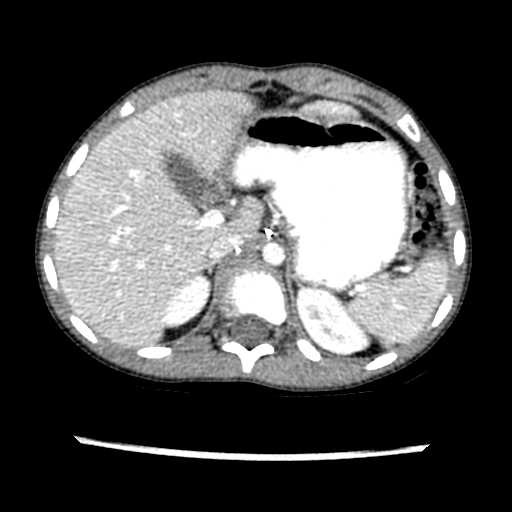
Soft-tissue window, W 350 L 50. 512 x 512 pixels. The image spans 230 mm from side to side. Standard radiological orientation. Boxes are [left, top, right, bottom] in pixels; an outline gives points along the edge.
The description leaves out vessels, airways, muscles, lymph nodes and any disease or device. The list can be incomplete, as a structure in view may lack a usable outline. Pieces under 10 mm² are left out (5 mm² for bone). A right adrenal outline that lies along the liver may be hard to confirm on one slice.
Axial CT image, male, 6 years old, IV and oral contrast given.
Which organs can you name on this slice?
Spinal canal, liver, gallbladder, spleen, stomach, large intestine, right adrenal gland, left adrenal gland, right kidney and left kidney.
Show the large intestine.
Outline 418,159 423,160 428,165 445,210 449,227 449,249 447,253 438,249 425,251 419,255 412,255 409,252 413,217 409,172 413,162.
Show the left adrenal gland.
At [292, 273, 301, 286].
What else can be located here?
Spinal canal: [230, 318, 266, 346]
Liver: outline 207,91 240,92 254,99 222,169 213,175 190,152 174,146 159,153 161,173 181,199 195,206 205,224 226,223 242,198 251,196 263,202 259,226 249,239 237,233 223,233 212,240 199,267 169,292 158,318 163,333 156,340 141,346 120,343 85,322 62,289 57,268 57,233 64,202 91,154 123,124 165,100; [298, 101, 361, 118]
Gallbladder: [162, 150, 215, 203]
Spleen: outline 430,252 443,254 447,261 445,286 432,315 410,341 381,344 360,321 350,304 351,301 358,295 405,278
Stomach: outline 280,111 319,121 352,120 370,124 390,137 405,154 409,224 403,245 389,265 345,290 335,291 301,282 294,270 292,239 270,192 267,189 240,189 228,174 230,157 246,124 257,115
Right adrenal gland: [200, 261, 216, 275]
Right kidney: [162, 276, 210, 327]
Left kidney: outline 302,287 316,288 336,296 368,334 371,341 369,345 348,355 334,353 319,346 305,330 298,314 296,296
Bones: [43, 255, 57, 288]; [46, 197, 59, 227]; [67, 144, 87, 175]; [70, 315, 96, 342]; [121, 102, 133, 115]; [138, 346, 170, 358]; outline 232,341 238,343 248,351 251,351 255,347 266,343 273,348 273,351 271,353 260,355 253,363 251,369 248,372 246,372 243,370 239,356 236,353 226,351 222,347 225,343; [231, 271, 285, 324]; [297, 339, 320, 361]; [366, 352, 396, 369]; [397, 114, 419, 141]; [432, 295, 452, 326]; [438, 170, 454, 204]; [453, 230, 465, 264]
Skin surface: outline 213,61 257,66 315,62 346,70 385,88 405,102 439,145 455,173 465,201 471,232 471,270 463,301 452,323 428,351 407,367 365,385 311,395 245,383 161,383 126,375 97,361 77,346 52,317 38,283 34,248 40,208 62,160 88,126 133,87 181,66